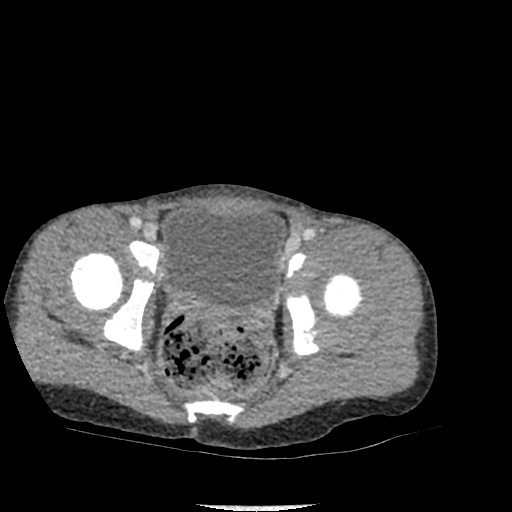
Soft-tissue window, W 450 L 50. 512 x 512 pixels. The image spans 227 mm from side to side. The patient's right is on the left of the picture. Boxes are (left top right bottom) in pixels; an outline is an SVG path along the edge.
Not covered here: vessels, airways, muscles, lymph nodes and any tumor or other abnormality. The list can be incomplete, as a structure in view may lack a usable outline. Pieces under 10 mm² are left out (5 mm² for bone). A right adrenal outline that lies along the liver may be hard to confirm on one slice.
Pediatric CT, axial slice, 4 y, male, with intravenous contrast.
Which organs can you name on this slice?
Urinary bladder, rectum, right femoral head and left femoral head.
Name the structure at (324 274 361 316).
Left femoral head.
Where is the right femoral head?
At (70 253 122 309).
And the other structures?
Urinary bladder: outline M180 208L261 209L278 215L285 223L286 233L281 245L279 283L274 298L252 311H230L184 303L168 296L164 288L162 223L168 213Z
Rectum: outline M179 308L214 311L230 319L251 316L263 323L276 347L269 375L255 393L248 397L184 396L167 386L158 369V338L167 317Z
Other bones: outline M137 280L150 282L152 284V290L143 309L141 319V345L138 349H130L109 339L104 333V326L129 299L134 283Z; (130 241 158 271); outline M214 400L235 405L239 407L240 410L233 418H230L227 414L224 413L202 412L196 413L192 420L188 417L187 406L189 404L195 402Z; (287 296 317 355); (288 254 304 274)
Skin surface: outline M204 184L258 188L316 208L361 218L385 229L412 252L431 287L437 328L434 375L417 404L399 414L348 422L313 441L261 450L218 448L89 425L64 417L49 404L24 363L4 306V292L24 245L42 225L65 212L92 204L129 200Z